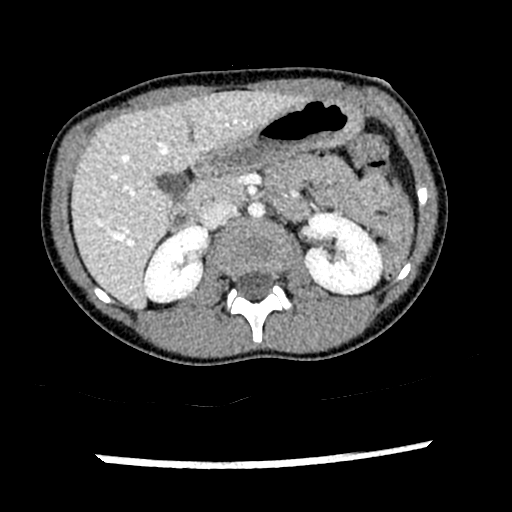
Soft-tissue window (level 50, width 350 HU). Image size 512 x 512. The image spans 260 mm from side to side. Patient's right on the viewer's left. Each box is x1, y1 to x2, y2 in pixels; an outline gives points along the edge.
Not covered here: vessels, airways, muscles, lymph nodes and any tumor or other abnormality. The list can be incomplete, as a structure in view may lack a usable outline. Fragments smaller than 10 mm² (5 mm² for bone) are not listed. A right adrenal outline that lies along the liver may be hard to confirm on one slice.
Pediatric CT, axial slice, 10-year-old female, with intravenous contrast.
Outlined structures:
- Liver: outline [229, 91, 301, 95, 307, 99, 273, 115, 246, 137, 215, 149, 187, 168, 155, 176, 156, 188, 172, 197, 173, 203, 167, 229, 144, 265, 142, 290, 145, 305, 142, 308, 128, 307, 92, 277, 76, 244, 71, 198, 78, 162, 97, 132, 118, 116]; about 53.5 cm² on this slice
- Right kidney: outline [195, 225, 204, 227, 208, 235, 207, 246, 200, 257, 203, 266, 200, 281, 190, 292, 179, 299, 168, 302, 152, 300, 145, 290, 145, 275, 153, 254, 165, 240, 184, 228]; about 9.0 cm² on this slice
- Gallbladder: x1=156 y1=174 x2=184 y2=194; about 1.2 cm² on this slice
- Duodenum: outline [178, 199, 181, 199, 183, 203, 198, 216, 198, 221, 171, 232, 169, 229, 170, 215]; x1=193 y1=155 x2=216 y2=179; outline [266, 188, 275, 189, 283, 198, 303, 201, 309, 208, 308, 216, 302, 221, 293, 221, 279, 215, 266, 198]; about 4.7 cm² on this slice
- Pancreas: x1=183 y1=175 x2=244 y2=213; about 4.1 cm² on this slice
- Stomach: outline [313, 97, 337, 97, 355, 104, 364, 116, 361, 129, 343, 143, 303, 151, 251, 169, 220, 173, 212, 165, 210, 158, 214, 152, 245, 140, 272, 118]; about 15.5 cm² on this slice
- Spinal canal: x1=242 y1=275 x2=268 y2=299
- Small intestine: outline [315, 151, 337, 155, 358, 180, 374, 173, 385, 178, 401, 211, 401, 241, 387, 239, 339, 209, 322, 207, 305, 187, 290, 187, 287, 193, 283, 193, 264, 182, 262, 170, 265, 167]; about 16.0 cm² on this slice
- Left kidney: outline [321, 213, 334, 213, 351, 220, 374, 241, 379, 251, 382, 269, 378, 282, 372, 288, 358, 294, 342, 294, 324, 289, 314, 281, 305, 264, 306, 252, 313, 247, 330, 252, 335, 249, 330, 237, 314, 231, 308, 223, 312, 216]; about 11.8 cm² on this slice
- Large intestine: outline [367, 132, 378, 134, 383, 138, 389, 158, 395, 166, 397, 178, 409, 199, 412, 209, 413, 231, 409, 254, 402, 268, 391, 281, 384, 276, 384, 264, 379, 241, 402, 243, 405, 239, 405, 221, 398, 197, 385, 175, 381, 171, 360, 172, 349, 155, 348, 149, 351, 143, 360, 134]; about 7.8 cm² on this slice
- Skeleton: x1=95 y1=289 x2=110 y2=302; outline [274, 286, 277, 286, 282, 290, 290, 305, 287, 308, 282, 307, 281, 309, 273, 309, 266, 315, 261, 326, 261, 341, 257, 342, 253, 339, 252, 327, 248, 320, 241, 313, 232, 313, 231, 307, 228, 306, 227, 302, 228, 295, 232, 290, 235, 290, 236, 297, 242, 297, 252, 304, 258, 304, 273, 292]; x1=398 y1=264 x2=410 y2=279; x1=418 y1=188 x2=427 y2=203
- Outer skin contour: outline [269, 67, 320, 67, 365, 74, 386, 82, 408, 104, 433, 148, 447, 194, 445, 235, 433, 271, 414, 302, 390, 327, 360, 347, 334, 357, 316, 360, 259, 358, 217, 365, 188, 365, 140, 351, 93, 321, 68, 293, 50, 263, 42, 237, 41, 197, 52, 143, 76, 113, 140, 82, 185, 72]